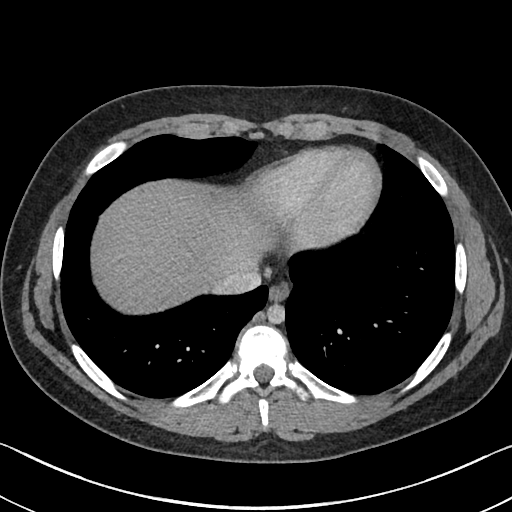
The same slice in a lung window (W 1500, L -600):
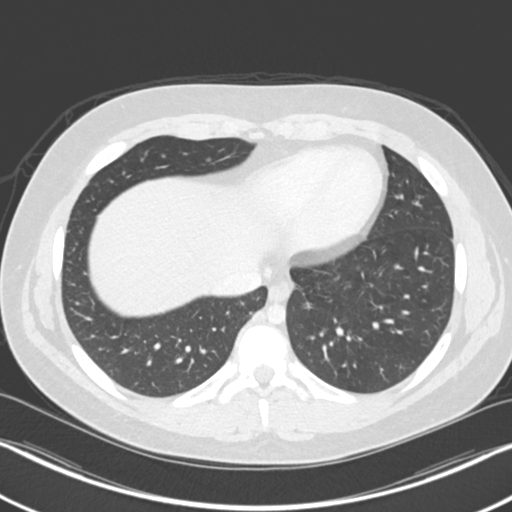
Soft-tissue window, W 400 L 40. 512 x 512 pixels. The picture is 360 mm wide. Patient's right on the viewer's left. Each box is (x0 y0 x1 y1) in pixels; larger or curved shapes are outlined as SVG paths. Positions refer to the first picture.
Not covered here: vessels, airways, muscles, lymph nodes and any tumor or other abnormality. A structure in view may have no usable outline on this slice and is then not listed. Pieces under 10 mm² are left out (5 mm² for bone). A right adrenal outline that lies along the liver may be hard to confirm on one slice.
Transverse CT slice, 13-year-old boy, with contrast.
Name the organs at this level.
Right lung, liver, heart, spinal canal, esophagus and left lung.
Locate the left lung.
Outline M384 146L400 154L423 175L439 195L449 215L453 230V303L443 332L412 373L382 391L355 393L327 383L296 356L286 328V303L294 289L290 277L292 265L304 256L305 264L329 260L349 250L368 233L386 192L388 169L382 152Z with a hole M337 327L344 331L340 336L335 332Z.
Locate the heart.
Outline M332 144L356 146L373 156L381 171L379 197L356 231L323 247L295 251L280 242L274 226L258 207L246 181L253 172L296 151Z.
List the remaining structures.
- Right lung: outline M163 134L190 140L234 137L253 142L255 147L240 165L231 169L196 177L149 179L112 200L97 216L89 240V279L99 299L122 316H149L200 296H239L260 286L266 287L267 298L239 330L229 356L212 375L182 393L149 397L118 384L92 360L75 338L62 306V261L70 211L88 181L135 144Z
- Liver: outline M161 179L217 187L243 185L255 207L272 227L276 246L261 255L254 272L229 273L202 293L171 306L130 314L109 305L98 292L92 272L94 238L102 216L115 201L144 184Z
- Spinal canal: (253 364 273 383)
- Esophagus: (269 282 289 302)
- Bones: (52 228 63 277); outline M73 346H77L109 379L114 389L122 396L121 398L108 392L86 373L74 355L72 348Z; outline M117 143H122L124 145L120 153L98 169L89 173L87 169L92 160L101 151Z; outline M228 362L232 365L234 364L236 366V370L221 384L213 397L207 398L188 406H177L174 404V402L178 398L203 384Z; outline M256 326H266L281 336L285 344L283 359L286 370L284 374L295 386L290 387L285 384L273 386L270 381L274 376V369L265 363H261L253 369V376L257 385L243 387L233 393L226 401H222L220 398L225 388L240 375L239 366L241 358L239 350L242 338L249 329Z; (259 399 268 425); outline M296 362L319 380L351 396L354 400L351 402L344 403L326 399L323 397H315L307 385L299 377L295 376L292 373L289 365L294 364Z; outline M446 334L449 335L450 339L447 348L440 360L420 381L407 388L414 379L419 368Z; outline M420 158L432 165L442 177L446 186L445 193H440L424 174L420 166Z; (456 245 466 291)
- Skin surface: outline M190 84H327L376 90L425 108L466 140L511 208V361L480 401L463 413L413 435L334 459L303 463H240L163 453L118 439L70 413L30 378L16 358L1 324L0 265L1 252L14 216L34 173L54 143L95 108L133 92Z